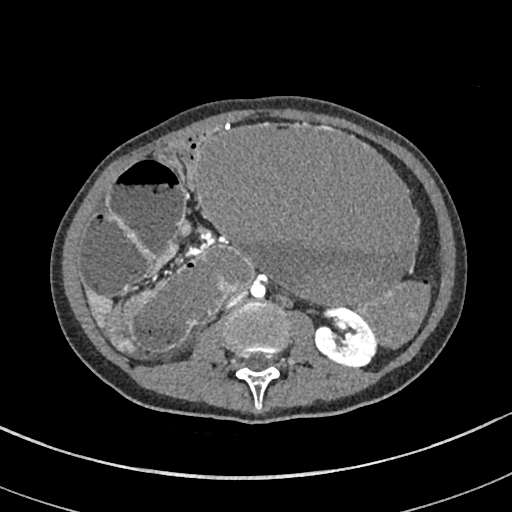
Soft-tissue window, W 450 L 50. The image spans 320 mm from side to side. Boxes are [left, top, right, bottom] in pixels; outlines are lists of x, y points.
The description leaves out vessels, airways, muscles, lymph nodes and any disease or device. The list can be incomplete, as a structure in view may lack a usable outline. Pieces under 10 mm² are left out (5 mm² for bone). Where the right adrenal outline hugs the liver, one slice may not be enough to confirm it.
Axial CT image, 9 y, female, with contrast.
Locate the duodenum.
At [202, 244, 254, 292].
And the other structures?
Spinal canal: [248, 354, 267, 371]
Stomach: outline 260,124 334,129 361,140 389,164 410,198 416,221 413,258 396,283 360,303 329,305 308,301 272,278 214,227 195,181 200,154 218,136 236,128
Small intestine: outline 141,159 155,160 177,177 185,197 185,216 192,230 180,251 167,264 116,295 111,300 112,304 118,307 136,294 150,290 196,256 213,273 222,301 219,316 198,333 188,350 160,361 129,357 108,341 94,319 77,272 78,249 86,223 115,179
Large intestine: outline 226,123 228,123 230,127 211,138 197,154 192,168 194,189 191,191 185,187 179,175 171,167 153,155 154,150 164,144; outline 421,279 426,279 429,282 430,290 429,303 421,326 416,334 401,347 396,349 384,347 369,323 359,312 358,307 385,294 406,280
Left kidney: outline 336,307 346,308 355,312 373,333 377,348 371,360 365,365 359,367 344,365 329,358 318,349 315,342 315,333 321,327 329,329 334,342 341,348 350,342 356,332 353,327 339,317 324,316 323,312 325,310
Bones: outline 244,367 254,372 260,372 269,367 274,367 279,372 279,375 276,378 272,378 268,382 267,387 263,390 261,396 261,406 259,408 256,406 254,394 248,382 245,379 239,378 236,375 236,372; [244, 303, 261, 309]; [247, 347, 275, 353]
Skin surface: outline 268,96 316,98 359,112 403,136 430,162 449,192 465,240 467,278 459,319 443,348 416,378 393,395 348,413 249,424 149,409 129,400 104,382 66,339 58,321 50,285 50,258 56,232 68,207 92,172 129,139 200,104